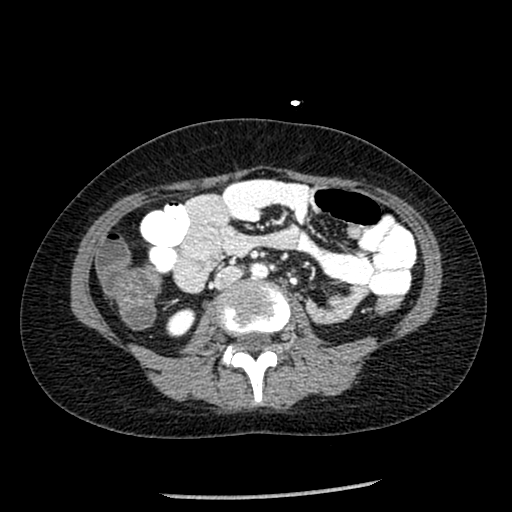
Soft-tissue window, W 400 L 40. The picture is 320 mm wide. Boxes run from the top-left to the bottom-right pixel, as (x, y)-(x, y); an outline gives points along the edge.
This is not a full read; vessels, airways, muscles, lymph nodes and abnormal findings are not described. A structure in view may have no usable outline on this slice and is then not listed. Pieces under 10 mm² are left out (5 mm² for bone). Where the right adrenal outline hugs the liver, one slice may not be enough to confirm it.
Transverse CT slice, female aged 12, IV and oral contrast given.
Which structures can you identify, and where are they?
- Large intestine: outline (112, 228) (121, 235) (132, 254) (129, 266) (133, 268) (148, 263) (162, 279) (161, 291) (154, 301) (155, 319) (148, 328) (141, 331) (132, 331) (124, 324) (115, 303) (103, 293) (98, 279) (94, 255) (105, 234); (374, 295)-(405, 316); about 18.3 cm² on this slice
- Small intestine: outline (258, 178) (345, 187) (376, 199) (414, 237) (416, 258) (410, 272) (408, 291) (396, 295) (370, 293) (346, 321) (315, 323) (309, 317) (304, 301) (309, 299) (324, 307) (329, 296) (345, 292) (350, 284) (329, 275) (307, 253) (263, 246) (252, 248) (241, 258) (226, 255) (211, 271) (201, 292) (191, 294) (179, 289) (172, 278) (160, 272) (148, 257) (148, 242) (140, 232) (144, 217) (167, 201) (184, 202) (201, 194) (220, 193) (232, 183); about 88.3 cm² on this slice
- Right kidney: (164, 307)-(196, 338); about 2.9 cm² on this slice
- Skeleton: outline (256, 284) (265, 285) (281, 294) (289, 307) (288, 320) (280, 329) (269, 332) (258, 330) (240, 332) (228, 329) (224, 323) (225, 315) (223, 312) (227, 299) (233, 292); outline (229, 346) (231, 346) (233, 350) (231, 353) (232, 355) (238, 352) (242, 352) (250, 356) (254, 361) (256, 361) (260, 355) (266, 351) (271, 351) (276, 355) (277, 359) (275, 365) (268, 366) (264, 370) (262, 377) (262, 395) (260, 401) (257, 402) (254, 398) (254, 391) (246, 371) (240, 366) (234, 366) (231, 363) (228, 364) (224, 361) (224, 354)
- Outer skin contour: outline (227, 118) (302, 122) (334, 128) (361, 138) (421, 177) (458, 216) (479, 256) (485, 279) (487, 310) (481, 341) (468, 372) (437, 405) (390, 427) (348, 435) (249, 433) (159, 439) (126, 435) (84, 421) (63, 409) (40, 386) (22, 346) (20, 306) (28, 270) (51, 226) (87, 184) (134, 148) (177, 128)